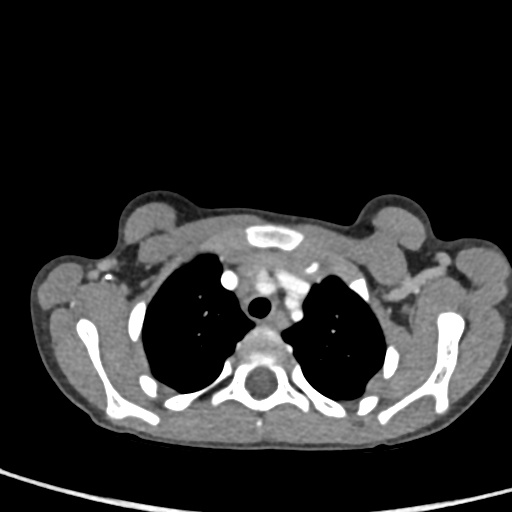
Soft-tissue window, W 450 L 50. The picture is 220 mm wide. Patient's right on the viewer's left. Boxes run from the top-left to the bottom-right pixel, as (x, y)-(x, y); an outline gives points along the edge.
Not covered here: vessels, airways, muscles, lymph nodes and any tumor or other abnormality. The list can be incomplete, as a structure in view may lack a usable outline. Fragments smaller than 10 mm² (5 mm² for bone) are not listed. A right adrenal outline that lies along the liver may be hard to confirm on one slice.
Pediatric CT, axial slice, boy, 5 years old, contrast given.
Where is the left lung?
Outline (329, 276) (339, 278) (369, 307) (385, 343) (381, 366) (367, 381) (363, 392) (352, 399) (333, 399) (313, 387) (294, 356) (293, 347) (282, 337) (286, 329) (304, 317) (303, 304) (311, 288).
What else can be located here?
Right lung: outline (202, 256) (217, 259) (221, 267) (219, 284) (235, 297) (240, 312) (251, 326) (235, 343) (210, 383) (183, 393) (152, 372) (144, 346) (144, 321) (148, 307) (165, 282)
Spinal canal: outline (260, 369) (265, 369) (269, 371) (273, 375) (276, 383) (273, 391) (264, 397) (257, 397) (253, 395) (247, 387) (247, 380) (249, 376) (253, 372)
Esophagus: (262, 310)-(289, 329)
Skeleton: outline (81, 319) (88, 320) (96, 329) (98, 335) (99, 359) (111, 386) (128, 402) (156, 415) (159, 419) (156, 424) (151, 424) (140, 417) (132, 415) (115, 418) (111, 417) (107, 413) (106, 409) (108, 404) (104, 384) (76, 329) (77, 323); (128, 302)-(145, 340); (139, 375)-(156, 397); outline (227, 361) (230, 363) (231, 371) (222, 378) (215, 386) (210, 387) (196, 396) (183, 409) (173, 410) (165, 405) (165, 402) (174, 396) (190, 394) (202, 390) (202, 379) (209, 374) (215, 374) (219, 377); outline (253, 354) (271, 356) (274, 359) (273, 363) (282, 368) (285, 372) (289, 385) (306, 398) (308, 402) (308, 409) (306, 411) (290, 402) (276, 404) (267, 410) (253, 409) (233, 398) (225, 399) (217, 404) (212, 402) (214, 395) (232, 382) (238, 367) (252, 361) (250, 357) with a hole (258, 364) (266, 364) (276, 373) (278, 380) (277, 389) (269, 397) (259, 401) (253, 399) (244, 388) (246, 374); outline (253, 226) (273, 226) (277, 228) (292, 230) (301, 234) (302, 239) (296, 246) (290, 250) (283, 249) (281, 247) (273, 245) (265, 247) (253, 245) (248, 241) (246, 232) (248, 228); outline (297, 365) (303, 377) (312, 388) (321, 395) (339, 404) (342, 407) (345, 413) (342, 417) (326, 415) (315, 406) (306, 393) (296, 384) (292, 378) (292, 372); (306, 263)-(317, 272); (350, 278)-(368, 299); (358, 396)-(377, 415); outline (445, 312) (453, 312) (459, 315) (464, 323) (457, 344) (456, 363) (448, 380) (447, 407) (441, 412) (436, 411) (435, 396) (424, 394) (399, 409) (385, 423) (381, 423) (378, 419) (379, 414) (421, 387) (434, 370) (437, 361) (438, 345) (437, 320) (439, 315); (383, 346)-(398, 378)
Outer skin contour: outline (155, 191) (179, 194) (207, 206) (270, 210) (333, 222) (350, 219) (368, 203) (383, 196) (406, 198) (416, 204) (444, 236) (484, 240) (510, 255) (510, 359) (482, 394) (451, 423) (422, 439) (398, 447) (358, 453) (192, 451) (153, 445) (108, 431) (76, 406) (48, 373) (34, 336) (31, 292) (40, 271) (53, 260) (65, 256) (95, 256) (106, 251) (116, 237) (127, 206) (139, 196)